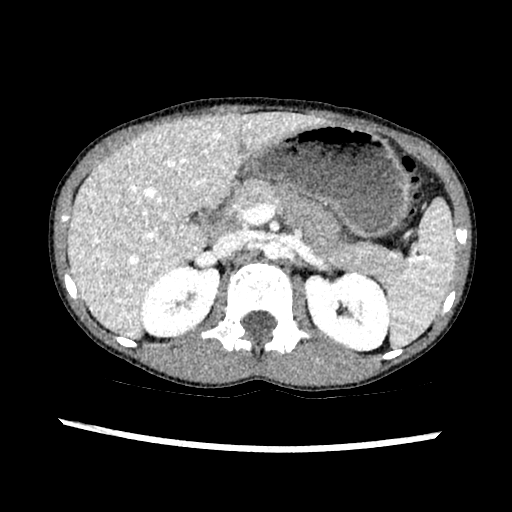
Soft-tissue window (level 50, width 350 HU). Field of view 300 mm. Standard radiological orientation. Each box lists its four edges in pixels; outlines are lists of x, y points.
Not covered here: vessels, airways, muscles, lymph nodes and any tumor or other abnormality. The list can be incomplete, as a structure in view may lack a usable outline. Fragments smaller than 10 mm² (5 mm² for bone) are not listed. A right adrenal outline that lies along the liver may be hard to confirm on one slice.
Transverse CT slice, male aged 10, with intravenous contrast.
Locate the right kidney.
Outline (179, 267) (195, 270) (214, 268) (217, 271) (218, 284) (213, 302) (205, 316) (190, 329) (172, 336) (154, 335) (146, 330) (142, 322) (144, 298) (151, 285) (160, 276); about 14.1 cm² on this slice.
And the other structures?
- Spinal canal: left=241, top=310, right=276, bottom=334
- Liver: outline (266, 112) (296, 113) (329, 122) (289, 131) (259, 147) (239, 165) (219, 199) (187, 215) (204, 232) (205, 244) (191, 259) (164, 271) (149, 284) (140, 305) (142, 333) (139, 337) (125, 336) (104, 326) (90, 311) (78, 290) (68, 251) (74, 204) (90, 173) (113, 152) (156, 128) (204, 117); about 85.9 cm² on this slice
- Spleen: outline (436, 197) (443, 198) (450, 211) (455, 248) (453, 270) (443, 299) (429, 324) (413, 340) (393, 349) (390, 347) (391, 309) (386, 288) (417, 259) (419, 225) (429, 204); about 20.2 cm² on this slice
- Stomach: outline (320, 125) (363, 130) (379, 137) (390, 147) (408, 185) (403, 215) (393, 228) (375, 236) (359, 235) (328, 203) (250, 170) (252, 155) (262, 147) (297, 130); about 38.1 cm² on this slice
- Pancreas: outline (248, 179) (261, 180) (272, 184) (276, 189) (276, 197) (273, 201) (252, 203) (248, 205) (239, 215) (230, 215) (228, 210) (236, 199) (242, 184); outline (342, 242) (371, 242) (380, 244) (384, 246) (392, 256) (405, 260) (408, 264) (395, 278) (388, 283) (383, 283) (366, 273) (342, 269) (323, 257) (327, 252); about 10.9 cm² on this slice
- Duodenum: outline (234, 180) (238, 182) (238, 188) (235, 197) (228, 206) (219, 229) (212, 237) (209, 237) (204, 228) (205, 216) (207, 212) (224, 196) (230, 184); about 2.8 cm² on this slice
- Small intestine: outline (278, 185) (284, 185) (328, 209) (352, 241) (339, 241) (325, 252) (315, 251) (310, 248) (304, 239) (302, 230) (291, 228) (286, 223) (278, 203); about 8.8 cm² on this slice
- Large intestine: outline (402, 153) (410, 155) (415, 160) (415, 171) (421, 177) (419, 187) (422, 192) (422, 197) (415, 208) (416, 212) (411, 217) (405, 217) (410, 196) (412, 193) (412, 188) (408, 182) (407, 173) (400, 159) (400, 154); about 2.6 cm² on this slice
- Left kidney: outline (349, 273) (361, 274) (373, 280) (387, 301) (387, 330) (382, 342) (374, 349) (359, 351) (336, 341) (315, 324) (308, 309) (305, 282) (310, 276) (318, 275) (332, 282); about 17.4 cm² on this slice
- Skeleton: left=64, top=275, right=76, bottom=298; left=116, top=336, right=135, bottom=346; outline (255, 263) (278, 268) (290, 284) (292, 319) (296, 327) (308, 336) (300, 337) (288, 352) (266, 349) (266, 344) (274, 337) (272, 332) (277, 325) (277, 319) (265, 309) (250, 310) (240, 318) (239, 322) (244, 329) (240, 338) (250, 343) (249, 349) (228, 350) (217, 338) (202, 337) (203, 332) (215, 328) (224, 320) (228, 304) (227, 293) (235, 275) (244, 266); left=383, top=349, right=402, bottom=359; left=443, top=292, right=454, bottom=312; left=455, top=229, right=467, bottom=243
- Outer skin contour: outline (231, 96) (313, 100) (362, 110) (422, 135) (454, 164) (471, 198) (475, 217) (473, 274) (455, 320) (419, 357) (372, 383) (352, 389) (307, 392) (263, 381) (220, 389) (197, 389) (161, 379) (107, 351) (91, 339) (71, 316) (52, 275) (48, 224) (54, 193) (72, 162) (92, 141) (120, 124) (183, 102)